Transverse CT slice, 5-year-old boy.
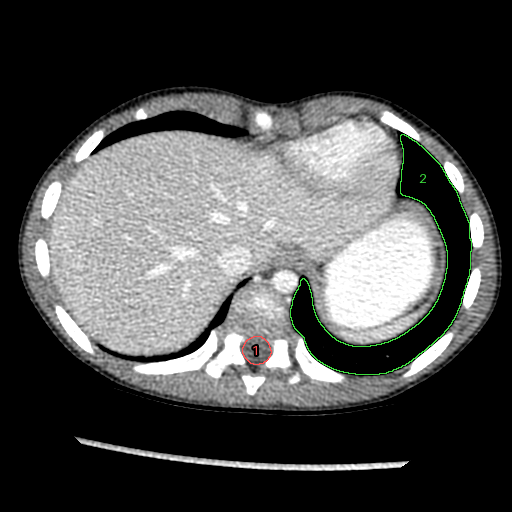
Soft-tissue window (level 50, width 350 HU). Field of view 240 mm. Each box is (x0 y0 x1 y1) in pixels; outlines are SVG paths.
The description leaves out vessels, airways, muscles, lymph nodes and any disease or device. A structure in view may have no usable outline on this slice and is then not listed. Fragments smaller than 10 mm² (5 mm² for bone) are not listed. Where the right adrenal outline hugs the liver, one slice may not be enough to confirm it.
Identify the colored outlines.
1: vertebral canal
2: left lung
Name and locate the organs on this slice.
The liver is at outline M166 131L202 134L270 149L312 192L356 201L391 200V205L376 221L322 260L312 258L293 244L275 250L261 266L232 286L204 328L184 346L152 354L120 351L91 336L60 296L52 269V223L66 188L89 158L129 138Z. The right lung is at outline M170 109H185L198 112L220 122L241 128L247 132V135L243 138L231 139L190 131H163L139 135L105 148L97 149L100 142L119 126Z; outline M228 298L229 306L225 318L219 325L212 328L209 331L205 341L198 348L189 353L163 357L170 354H175L191 342L208 326V324L221 304Z. Vertebral canal: (242 336 271 364). The esophagus is at (267 247 314 276). The heart is at outline M354 115L375 119L397 144L399 161L394 191L384 199H365L317 189L302 180L285 158L284 147L290 141L315 134Z. The left lung is at outline M401 134L416 141L440 164L457 192L469 222V276L451 324L411 361L379 374L339 371L317 360L292 324L290 308L302 278L309 285L313 308L320 323L337 340L353 346L387 342L413 327L434 305L445 278L447 251L434 217L423 203L400 193Z. The stomach is at outline M407 202L416 203L426 211L438 234L435 270L426 292L408 313L384 325L364 330L329 326L321 317L316 301L315 281L320 268L342 245Z. Spleen: outline M429 298H431V303L427 309L408 327L391 337L368 343H356L342 339L338 337L335 333L366 332L382 328L409 316Z. The bone is at (35 239 50 275); (41 182 61 218); outline M56 306L61 307L87 337L92 350L91 352L86 351L82 348L68 334L57 316Z; (75 131 102 161); outline M212 331L215 332L217 339L216 348L198 369L176 372L171 374H147L137 371L135 369V367L138 365L164 362L191 354L199 349L206 342Z; (136 109 146 118); outline M232 333H235L242 337V340L239 343V350L244 359V362L242 364L229 363L221 370L218 377H213L206 371V367L211 361L215 360L224 349V340L229 334Z; (242 375 264 394); (256 113 271 129); (265 340 290 368); (290 375 299 383); outline M300 339L303 341L305 349L312 358L321 365L340 375L342 378L339 381L333 382L313 379L306 374L296 358V348L298 341Z; (381 112 419 139); outline M449 333L452 335L451 339L444 350L437 357L419 371L408 376L405 375L411 368L413 362L419 356L442 337Z; (444 162 464 191); (463 268 480 307); (470 213 483 247). Body surface (skin) at outline M180 86L217 88L269 102L338 90L364 92L397 104L434 130L472 173L497 229L501 256L500 287L493 310L478 333L447 364L406 391L377 403L332 413H248L174 405L122 387L80 361L53 334L24 287L18 263V238L24 211L36 184L51 162L90 124L140 95Z.